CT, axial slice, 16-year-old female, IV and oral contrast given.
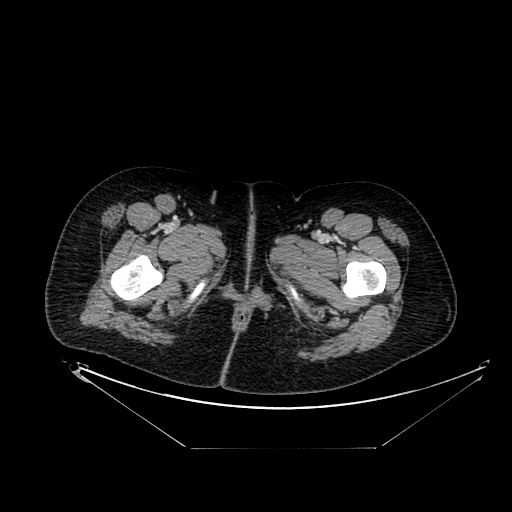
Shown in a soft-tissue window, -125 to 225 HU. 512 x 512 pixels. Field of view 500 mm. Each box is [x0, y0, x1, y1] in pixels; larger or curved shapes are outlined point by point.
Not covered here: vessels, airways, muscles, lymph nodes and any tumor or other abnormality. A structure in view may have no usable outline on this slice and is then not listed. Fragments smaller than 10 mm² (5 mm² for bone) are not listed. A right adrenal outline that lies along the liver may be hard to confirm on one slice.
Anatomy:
Upper right femur: [111, 255, 161, 300]
Upper left femur: [344, 262, 385, 297]
Remaining bones: [192, 284, 203, 296]
Body surface (skin): outline 137,166 162,166 192,172 216,186 233,181 271,181 295,194 325,184 354,181 375,182 396,190 424,218 449,268 457,296 457,313 450,332 434,347 365,381 336,391 297,397 256,397 218,388 185,387 105,355 63,345 50,331 44,311 46,281 62,229 74,207 91,188 114,172